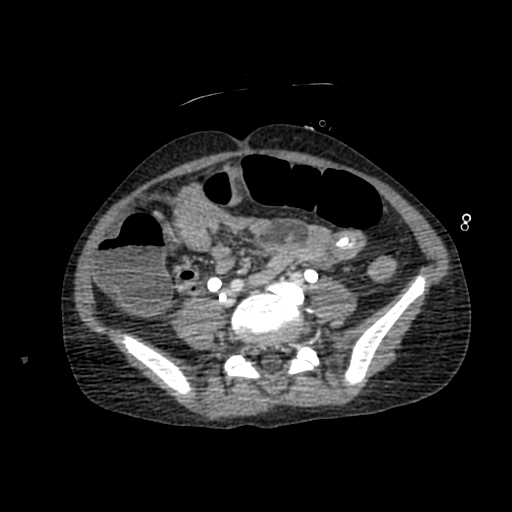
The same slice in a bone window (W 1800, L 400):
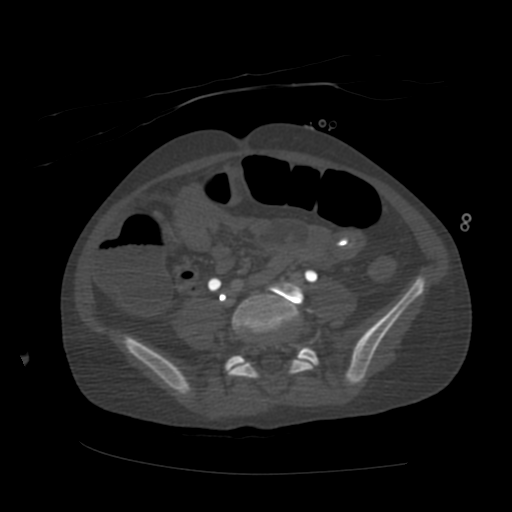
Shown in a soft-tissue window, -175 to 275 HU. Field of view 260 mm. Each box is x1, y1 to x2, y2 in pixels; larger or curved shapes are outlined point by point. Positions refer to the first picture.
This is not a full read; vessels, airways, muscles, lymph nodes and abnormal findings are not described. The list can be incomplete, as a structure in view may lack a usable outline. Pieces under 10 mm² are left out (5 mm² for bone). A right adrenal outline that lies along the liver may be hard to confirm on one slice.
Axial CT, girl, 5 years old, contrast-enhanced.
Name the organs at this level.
Small intestine and large intestine.
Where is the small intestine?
Outline [193, 189, 209, 206, 231, 216, 291, 219, 332, 232, 362, 235, 369, 239, 369, 243, 356, 257, 335, 267, 295, 263, 264, 281, 251, 284, 248, 277, 261, 261, 262, 251, 253, 243, 221, 229, 218, 235, 231, 250, 233, 267, 225, 273, 207, 276, 202, 289, 195, 295, 189, 295, 176, 286, 172, 262, 182, 236, 182, 201].
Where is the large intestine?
Outline [247, 152, 268, 153, 356, 172, 380, 190, 385, 202, 385, 215, 380, 224, 370, 231, 343, 230, 296, 211, 252, 204, 222, 207, 210, 202, 195, 183, 190, 183, 179, 194, 180, 233, 175, 249, 166, 259, 172, 288, 166, 309, 154, 315, 132, 313, 96, 285, 91, 272, 95, 244, 133, 199, 164, 181]; x1=368 y1=256 x2=396 y2=280.
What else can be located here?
Skeleton: outline [126, 336, 140, 342, 171, 362, 185, 378, 189, 390, 185, 393, 181, 393, 176, 389, 170, 387, 154, 371, 130, 353, 124, 343]; x1=224 y1=355 x2=258 y2=378; x1=231 y1=294 x2=298 y2=332; x1=289 y1=345 x2=318 y2=373; outline [418, 277, 423, 278, 423, 291, 407, 305, 385, 333, 373, 353, 363, 378, 355, 383, 349, 382, 346, 379, 345, 374, 350, 366, 352, 353, 357, 341, 367, 329, 385, 315, 401, 299]
Outer skin contour: outline [272, 124, 305, 126, 336, 138, 406, 188, 445, 227, 461, 262, 471, 306, 469, 342, 459, 368, 438, 391, 412, 403, 367, 415, 319, 419, 280, 427, 184, 427, 139, 419, 98, 405, 78, 385, 62, 335, 62, 284, 80, 235, 116, 187, 161, 146, 194, 132, 213, 130, 242, 136]